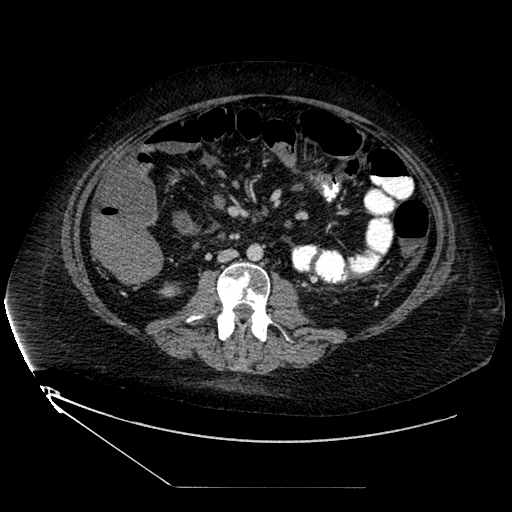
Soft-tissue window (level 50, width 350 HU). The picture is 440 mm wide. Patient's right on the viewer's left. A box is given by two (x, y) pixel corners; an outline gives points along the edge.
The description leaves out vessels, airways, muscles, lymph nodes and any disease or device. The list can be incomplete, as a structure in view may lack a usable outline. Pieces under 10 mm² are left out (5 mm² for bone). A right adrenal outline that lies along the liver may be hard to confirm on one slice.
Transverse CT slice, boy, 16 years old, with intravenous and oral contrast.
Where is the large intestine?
Outline (96, 204) (114, 206) (129, 220) (144, 227) (153, 235) (163, 257) (163, 266) (154, 277) (138, 283) (123, 283) (92, 256) (89, 251) (90, 224) (92, 209); outline (410, 197) (417, 197) (426, 202) (430, 213) (430, 228) (427, 236) (417, 247) (414, 254) (410, 257) (406, 257) (398, 245) (392, 222) (392, 214) (394, 208) (399, 202).
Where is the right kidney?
Outline (167, 282) (176, 286) (177, 292) (171, 298) (161, 298) (158, 295) (158, 292) (160, 288).
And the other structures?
- Small intestine: outline (217, 105) (235, 109) (252, 107) (265, 120) (281, 118) (299, 133) (304, 129) (300, 112) (310, 107) (321, 108) (353, 124) (363, 135) (367, 149) (384, 145) (402, 158) (415, 188) (411, 194) (399, 198) (391, 208) (388, 217) (392, 242) (372, 272) (359, 279) (329, 283) (311, 272) (296, 271) (290, 260) (290, 250) (296, 245) (312, 244) (347, 256) (362, 249) (359, 234) (369, 216) (362, 196) (371, 184) (366, 170) (362, 168) (345, 181) (328, 202) (306, 176) (317, 173) (318, 169) (299, 159) (296, 169) (291, 170) (258, 140) (247, 142) (237, 133) (213, 143) (202, 143) (182, 153) (155, 151) (151, 154) (151, 168) (147, 176) (156, 200) (156, 218) (151, 225) (136, 221) (110, 201) (93, 199) (110, 165) (136, 142) (167, 124); outline (176, 210) (184, 210) (188, 213) (197, 223) (203, 232) (203, 235) (192, 237) (178, 231) (173, 225) (171, 219) (172, 213); outline (205, 151) (211, 152) (221, 157) (225, 161) (225, 163) (220, 167) (218, 166) (208, 169) (204, 168) (200, 165) (199, 160) (202, 152)
- Skeleton: (186, 314)-(202, 322); outline (236, 263) (249, 263) (258, 266) (267, 275) (269, 292) (265, 312) (271, 322) (267, 325) (264, 341) (256, 337) (251, 330) (251, 315) (254, 311) (245, 302) (239, 303) (232, 309) (235, 314) (233, 331) (224, 340) (219, 337) (217, 319) (223, 311) (223, 306) (218, 295) (217, 283) (222, 268) (227, 268)
- Outer skin contour: outline (242, 60) (304, 62) (346, 72) (395, 98) (433, 135) (461, 177) (477, 209) (501, 278) (505, 305) (503, 319) (493, 350) (483, 367) (412, 401) (324, 419) (209, 409) (111, 387) (54, 368) (36, 372) (29, 367) (10, 326) (4, 294) (30, 224) (63, 164) (105, 116) (145, 87) (198, 66)